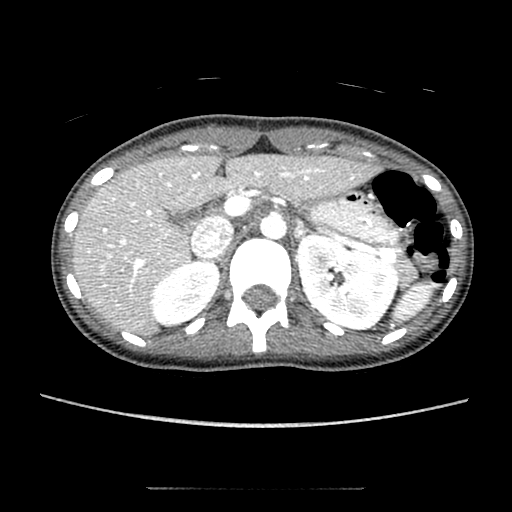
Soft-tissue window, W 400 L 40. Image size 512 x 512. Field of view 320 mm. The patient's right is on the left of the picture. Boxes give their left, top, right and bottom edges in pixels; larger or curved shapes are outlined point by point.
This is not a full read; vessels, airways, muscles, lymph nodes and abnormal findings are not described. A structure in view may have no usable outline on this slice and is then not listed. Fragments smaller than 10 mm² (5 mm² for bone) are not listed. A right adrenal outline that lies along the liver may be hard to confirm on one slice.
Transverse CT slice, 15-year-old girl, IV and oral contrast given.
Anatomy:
Spinal canal: outline (259, 282) (269, 285) (275, 292) (275, 297) (273, 301) (268, 306) (259, 309) (248, 302) (245, 294) (247, 289) (251, 285)
Liver: outline (260, 154) (332, 155) (379, 165) (382, 169) (360, 185) (312, 198) (293, 199) (263, 187) (245, 185) (186, 210) (169, 210) (167, 215) (175, 222) (197, 219) (190, 233) (191, 256) (167, 271) (151, 291) (148, 308) (159, 331) (151, 336) (124, 331) (92, 306) (74, 277) (72, 252) (80, 216) (92, 196) (105, 183) (142, 162) (202, 155) (221, 156) (215, 172) (221, 177) (226, 160); about 84.9 cm² on this slice
Spleen: outline (422, 282) (433, 285) (431, 290) (432, 295) (429, 301) (416, 315) (410, 319) (403, 323) (394, 323) (391, 320) (392, 315) (402, 295) (412, 286); about 4.1 cm² on this slice
Stomach: outline (349, 190) (359, 190) (375, 202) (385, 217) (403, 233) (403, 244) (376, 246) (324, 225) (314, 227) (300, 216) (294, 205) (296, 202) (314, 200); about 14.2 cm² on this slice
Pancreas: outline (398, 251) (401, 251) (404, 254) (417, 271) (416, 279) (401, 290) (399, 289) (400, 275) (396, 266); about 2.1 cm² on this slice
Duodenum: left=172, top=205, right=210, bottom=220
Large intestine: outline (390, 166) (401, 169) (422, 184) (441, 206) (452, 252) (451, 270) (443, 285) (431, 283) (422, 277) (406, 252) (408, 232) (386, 214) (370, 188) (369, 182); about 20.5 cm² on this slice
Right kidney: outline (194, 261) (205, 261) (216, 266) (218, 283) (214, 293) (204, 307) (189, 319) (173, 324) (160, 321) (151, 308) (152, 297) (156, 289) (171, 272); about 11.9 cm² on this slice
Left kidney: outline (309, 234) (326, 236) (347, 250) (383, 259) (395, 268) (398, 278) (396, 289) (375, 324) (366, 329) (346, 327) (330, 320) (310, 301) (304, 291) (297, 258) (299, 244); about 26.1 cm² on this slice
Skeleton: left=64, top=213, right=77, bottom=231; left=66, top=274, right=80, bottom=297; left=92, top=168, right=113, bottom=185; left=122, top=332, right=144, bottom=345; left=184, top=146, right=196, bottom=151; left=186, top=318, right=203, bottom=333; outline (255, 239) (267, 239) (279, 245) (285, 251) (291, 269) (284, 299) (287, 324) (284, 326) (276, 322) (266, 330) (265, 349) (262, 351) (255, 351) (252, 348) (252, 333) (244, 323) (234, 325) (227, 323) (234, 297) (230, 282) (232, 260) (240, 246) with a hole (257, 283) (268, 285) (280, 297) (279, 302) (260, 317) (257, 317) (241, 299) (243, 292); left=325, top=322, right=343, bottom=335; left=382, top=329, right=405, bottom=343; left=424, top=176, right=439, bottom=189; left=442, top=279, right=456, bottom=301; left=450, top=220, right=461, bottom=237
Outer skin contour: outline (205, 114) (311, 116) (340, 120) (392, 138) (437, 167) (461, 198) (473, 234) (469, 288) (446, 327) (429, 344) (405, 359) (352, 371) (312, 371) (292, 367) (205, 372) (151, 369) (117, 359) (86, 337) (66, 313) (52, 277) (52, 232) (62, 203) (77, 180) (113, 148) (160, 124)